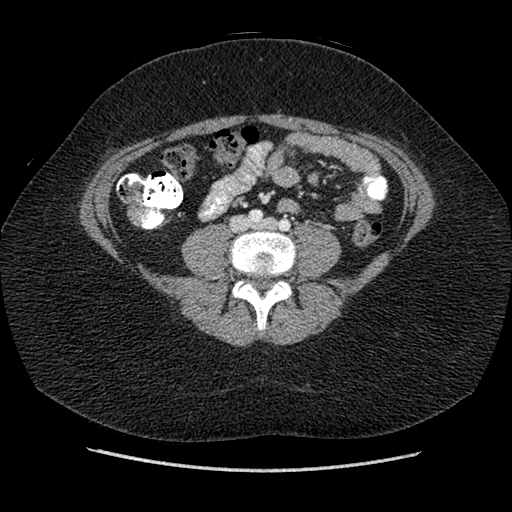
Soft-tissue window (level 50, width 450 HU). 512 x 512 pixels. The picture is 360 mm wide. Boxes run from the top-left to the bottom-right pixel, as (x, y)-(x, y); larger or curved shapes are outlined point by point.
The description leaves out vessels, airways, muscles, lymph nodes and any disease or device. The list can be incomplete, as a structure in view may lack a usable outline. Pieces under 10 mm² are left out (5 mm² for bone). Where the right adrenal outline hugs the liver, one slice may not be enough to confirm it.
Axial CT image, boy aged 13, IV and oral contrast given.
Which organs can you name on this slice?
Small intestine and large intestine.
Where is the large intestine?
Outline (181, 143) (193, 145) (197, 153) (194, 175) (180, 184) (183, 192) (182, 200) (174, 208) (160, 209) (163, 219) (157, 226) (147, 229) (134, 226) (128, 219) (126, 206) (117, 195) (117, 181) (128, 173) (137, 174) (145, 179) (152, 170) (166, 170) (159, 158) (160, 153) (166, 148); (207, 124)-(260, 168); (351, 218)-(382, 247).
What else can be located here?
Small intestine: outline (292, 132) (337, 136) (376, 154) (381, 161) (380, 171) (387, 181) (387, 193) (380, 202) (381, 212) (364, 213) (362, 217) (349, 221) (336, 221) (334, 208) (351, 199) (365, 173) (353, 171) (337, 157) (317, 151) (307, 153) (295, 145) (297, 152) (294, 155) (283, 152) (283, 163) (298, 173) (297, 183) (283, 187) (269, 175) (258, 178) (248, 191) (232, 199) (223, 214) (209, 221) (198, 219) (198, 210) (211, 185) (237, 168) (247, 147) (269, 140) (276, 148) (285, 135); (275, 198)-(300, 213); (306, 171)-(319, 185)
Skeleton: (232, 232)-(294, 273); outline (239, 281) (243, 282) (241, 284) (242, 286) (249, 284) (257, 292) (261, 299) (263, 299) (273, 286) (278, 282) (285, 282) (289, 286) (291, 292) (290, 294) (285, 299) (276, 301) (270, 307) (265, 319) (265, 326) (262, 329) (258, 328) (257, 314) (253, 305) (246, 299) (234, 296) (233, 294) (233, 289)
Outer skin contour: outline (249, 36) (319, 42) (346, 50) (379, 68) (460, 145) (503, 199) (510, 217) (511, 271) (510, 294) (499, 332) (472, 390) (453, 408) (430, 421) (393, 435) (357, 441) (266, 436) (199, 445) (159, 443) (110, 431) (60, 407) (43, 395) (24, 363) (1, 294) (0, 240) (1, 226) (26, 185) (92, 103) (129, 71) (172, 52)